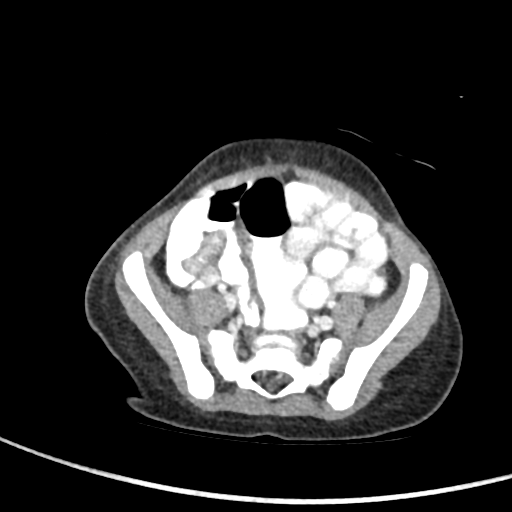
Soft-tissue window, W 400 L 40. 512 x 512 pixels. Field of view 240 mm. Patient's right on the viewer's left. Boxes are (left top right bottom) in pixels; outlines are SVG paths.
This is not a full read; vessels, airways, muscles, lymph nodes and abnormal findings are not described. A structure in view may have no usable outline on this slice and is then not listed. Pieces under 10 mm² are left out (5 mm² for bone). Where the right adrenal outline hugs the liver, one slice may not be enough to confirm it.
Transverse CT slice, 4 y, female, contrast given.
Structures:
| Label | Position |
|---|---|
| Small bowel | outline M245 181L249 182L237 198L235 216L247 240L249 265L260 304L256 327L244 324L236 292L228 282L223 279L210 284L189 271L177 257L165 252L170 226L185 205L212 190Z; outline M291 181L305 182L339 196L356 210L377 220L387 249V260L380 270L386 282L383 292L372 297L359 292H341L319 308H307L298 302L296 291L311 274L312 268L308 259L293 257L285 250V240L293 227L287 196V185Z; area 35.3 cm² |
| Large bowel | outline M166 257H171L178 260L189 273L194 275L198 280L209 286L200 289H187L174 284L166 274Z; outline M262 175L278 177L284 183L292 224L283 237L282 250L291 258L301 259L307 268V275L294 291L297 304L308 317L307 324L301 329L265 332L261 326L262 305L250 260V243L237 216V203L251 182Z; area 16.6 cm² |
| Bone | outline M135 251L142 255L148 283L164 313L182 331L195 336L198 341L200 361L213 378V392L205 399L197 398L188 391L184 371L171 340L126 281L123 263Z; outline M212 330H221L233 338L235 356L241 363H246L255 356L256 351L260 349L255 341L263 335L276 334L289 338L295 344L293 349L295 359L304 367L311 366L317 359L320 345L324 340L338 339L341 347L336 358L329 363L327 376L320 383L309 384L302 392L268 397L253 389L240 387L235 380L224 378L214 363L208 341V334Z with a hole M259 369L284 371L293 378V381L272 396L250 377Z; outline M413 263L420 264L428 273L420 304L374 360L353 403L342 410L334 409L327 401L330 388L344 374L347 361L353 350L375 341L392 322L406 293L409 269Z |
| Body surface (skin) | outline M261 135L314 138L354 154L377 176L435 262L457 313L462 355L449 393L423 422L402 431L348 443L303 445L264 437L235 440L195 433L150 419L136 408L126 372L96 335L86 316L85 293L90 276L116 238L201 159L230 142Z |